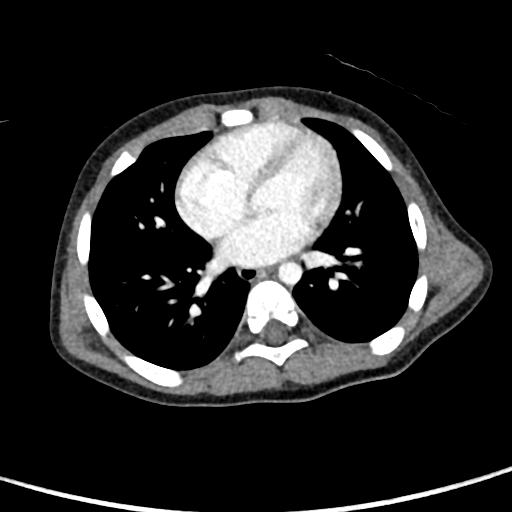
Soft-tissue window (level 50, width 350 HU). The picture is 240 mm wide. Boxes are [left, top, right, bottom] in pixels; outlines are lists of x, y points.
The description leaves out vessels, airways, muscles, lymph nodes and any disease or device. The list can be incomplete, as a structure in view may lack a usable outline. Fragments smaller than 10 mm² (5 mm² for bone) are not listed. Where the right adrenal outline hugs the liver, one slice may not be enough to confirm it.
Pediatric CT, axial slice, boy aged 2, contrast given.
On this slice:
| Label | Position |
|---|---|
| Spinal canal | [264, 320, 287, 345] |
| Right lung | outline 201,132 211,135 185,162 173,189 173,203 179,217 211,248 203,267 196,270 198,278 187,301 187,318 192,321 202,314 197,299 203,298 213,282 228,270 246,282 248,289 241,317 224,348 207,363 176,369 140,357 112,332 90,282 92,220 108,184 133,164 146,147 166,138 with a hole 155,215 166,223 163,228 155,226; 48.8 cm² |
| Left lung | outline 310,119 342,128 377,161 401,197 415,244 417,269 405,308 390,327 363,341 346,341 327,333 309,317 294,296 296,285 314,270 328,274 327,289 330,292 337,292 341,282 349,282 359,288 346,269 354,268 360,272 367,266 366,252 358,245 347,245 338,255 317,245 342,206 344,175 337,149 327,137 306,123 with a hole 362,197 365,202 360,217 348,225 342,216 343,210 352,207; 30.9 cm² |
| Heart | outline 261,122 295,124 324,138 337,155 341,196 332,218 311,243 279,261 254,267 231,259 190,227 178,211 175,191 182,170 206,144 230,130; 40.1 cm² |
| Esophagus | [239, 268, 258, 280] |
| Bones | [77, 214, 90, 263]; outline 85,296 91,297 95,300 105,317 107,322 107,330 103,335 95,328 87,314 84,303; [112, 152, 134, 174]; outline 127,356 139,358 156,366 171,370 177,374 180,382 174,386 167,386 155,383 133,369 125,359; [223, 110, 251, 125]; outline 297,339 303,340 307,344 292,352 281,364 277,364 272,360 259,355 245,355 240,357 239,359 236,357 237,354 239,354 253,344 260,344 267,347 275,348 284,346; [247, 281, 297, 332]; outline 355,130 358,130 366,134 377,143 388,157 391,164 390,169 386,168 362,143 354,133; [371, 327, 403, 354]; [408, 204, 426, 248]; [409, 276, 427, 310] |
| Skin surface | outline 260,86 301,86 323,90 348,98 382,118 409,147 453,217 487,253 491,277 483,296 459,323 399,373 307,401 227,407 163,405 129,395 75,369 60,356 52,342 50,288 60,228 74,185 86,161 119,126 155,106 196,94 |